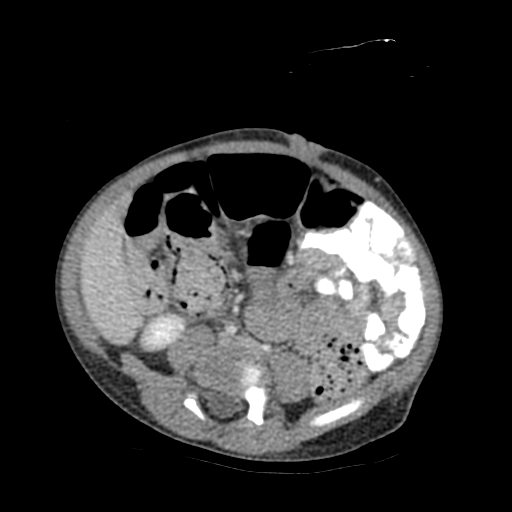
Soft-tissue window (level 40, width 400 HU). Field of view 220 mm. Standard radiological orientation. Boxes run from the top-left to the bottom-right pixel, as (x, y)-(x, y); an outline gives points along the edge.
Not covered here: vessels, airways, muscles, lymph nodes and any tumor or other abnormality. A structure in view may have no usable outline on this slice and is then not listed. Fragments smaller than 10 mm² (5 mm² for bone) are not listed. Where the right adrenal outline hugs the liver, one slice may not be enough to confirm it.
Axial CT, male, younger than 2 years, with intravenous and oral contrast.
Structures:
The liver is at outline (129, 188) (131, 191) (121, 210) (121, 248) (131, 302) (141, 315) (142, 322) (131, 342) (117, 345) (107, 340) (90, 319) (81, 294) (80, 272) (83, 249) (94, 222) (114, 199). Small intestine: outline (368, 199) (398, 223) (417, 253) (425, 316) (411, 352) (373, 376) (360, 342) (336, 331) (330, 331) (307, 355) (295, 349) (292, 339) (270, 342) (251, 333) (243, 322) (244, 307) (247, 302) (255, 307) (264, 307) (275, 299) (278, 276) (293, 237) (293, 219) (305, 232) (320, 235) (339, 232) (351, 224). Large intestine at outline (224, 152) (273, 152) (293, 156) (304, 161) (313, 172) (344, 183) (365, 201) (345, 227) (332, 232) (307, 231) (295, 216) (291, 218) (291, 238) (277, 271) (274, 296) (265, 305) (252, 302) (242, 266) (236, 234) (246, 225) (216, 219) (215, 223) (224, 228) (229, 246) (237, 258) (237, 263) (228, 265) (231, 290) (225, 301) (226, 312) (196, 323) (190, 323) (171, 310) (145, 316) (134, 305) (126, 271) (122, 231) (126, 203) (140, 184) (149, 181) (160, 170) (183, 160) (203, 160) (208, 154); outline (333, 333) (357, 342) (369, 370) (369, 377) (358, 391) (328, 405) (318, 406) (314, 403) (310, 392) (308, 360). Right kidney: (139, 313)-(186, 351). Skeleton: (184, 398)-(203, 418); (245, 386)-(265, 424); (314, 401)-(359, 424). The outer skin contour is at outline (241, 129) (276, 130) (300, 136) (338, 152) (378, 175) (417, 228) (435, 268) (441, 292) (441, 327) (435, 351) (407, 415) (396, 429) (344, 453) (317, 459) (262, 461) (226, 455) (163, 433) (124, 410) (95, 383) (67, 339) (56, 309) (55, 282) (60, 252) (75, 220) (104, 186) (164, 150) (213, 134).